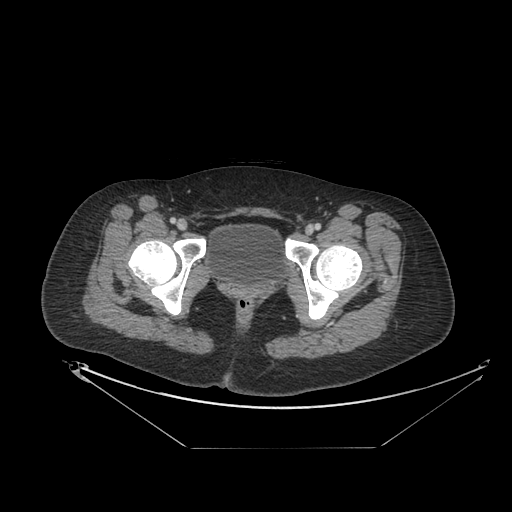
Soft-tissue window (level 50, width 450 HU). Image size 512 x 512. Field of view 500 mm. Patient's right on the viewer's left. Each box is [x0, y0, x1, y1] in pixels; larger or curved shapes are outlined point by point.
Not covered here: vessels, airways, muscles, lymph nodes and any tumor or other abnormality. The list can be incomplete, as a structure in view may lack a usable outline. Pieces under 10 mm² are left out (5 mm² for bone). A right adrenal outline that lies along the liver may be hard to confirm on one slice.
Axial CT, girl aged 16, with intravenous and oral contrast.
Anatomy:
[{"structure": "head of the right femur", "location": ["[129, 240, 176, 286]"]},
{"structure": "bladder", "location": ["outline 238,224 265,225 279,233 286,263 287,274 284,279 267,283 228,282 217,279 208,272 205,258 211,230"]},
{"structure": "uterus with cervix", "location": ["[234, 285, 258, 297]"]},
{"structure": "rectum", "location": ["[236, 298, 253, 323]"]},
{"structure": "head of the left femur", "location": ["[316, 245, 361, 290]"]},
{"structure": "remaining bones", "location": ["outline 189,238 203,238 205,240 205,253 191,264 185,285 183,287 181,310 179,313 174,315 166,309 163,302 155,296 151,290 156,286 164,284 172,277 175,278 180,273 182,269 182,261 180,256 173,251 173,245 179,240", "outline 289,238 313,244 318,249 318,252 310,264 310,276 313,280 317,278 325,287 334,290 338,294 338,296 328,306 326,312 319,319 312,319 308,314 309,303 307,300 301,267 296,262 289,259 285,254 285,242", "[379, 278, 389, 291]"]},
{"structure": "body surface (skin)", "location": ["outline 238,164 292,170 342,186 388,194 412,206 431,228 449,272 455,311 446,337 416,357 357,383 284,399 261,399 242,397 221,387 180,385 107,355 73,349 49,331 40,303 46,268 67,221 84,200 98,190 123,180 169,180 216,166"]}]